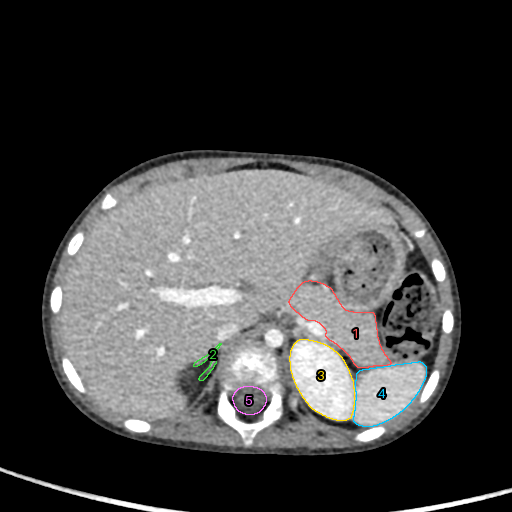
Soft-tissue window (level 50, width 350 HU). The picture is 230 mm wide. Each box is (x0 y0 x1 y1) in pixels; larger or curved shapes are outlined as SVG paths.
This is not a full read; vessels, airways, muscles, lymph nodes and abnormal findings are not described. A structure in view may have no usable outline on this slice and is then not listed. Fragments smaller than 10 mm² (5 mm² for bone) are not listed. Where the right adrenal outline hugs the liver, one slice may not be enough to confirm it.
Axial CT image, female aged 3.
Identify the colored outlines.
1: pancreas
2: right adrenal gland
3: left kidney
4: spleen
5: spinal canal
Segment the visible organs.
[{"structure": "spinal canal", "location": ["(232 386 266 414)"]},
{"structure": "liver", "location": ["outline M248 169L289 171L336 186L384 210L394 218L395 225L368 221L343 230L324 246L277 309L242 329L233 322L219 325L215 333L216 343L185 365L176 378L177 388L186 401L183 412L178 416L161 421L146 420L105 407L84 385L67 351L62 332L65 285L85 238L108 211L145 188L184 177Z"]},
{"structure": "spleen", "location": ["outline M418 361L426 366V376L415 397L402 411L373 426H362L353 421L356 399L355 380L359 370Z"]},
{"structure": "stomach", "location": ["outline M370 224L388 227L398 235L403 249L401 265L391 289L379 303L368 308H351L342 300L332 276L329 274L321 277L311 268L337 237L353 228Z"]},
{"structure": "pancreas", "location": ["outline M308 280L330 287L346 310L374 313L379 343L390 364L357 367L341 348L325 336L326 331L318 322L305 319L290 306L288 301L296 288Z"]},
{"structure": "large intestine", "location": ["outline M409 266L418 268L431 280L439 301L440 325L435 341L426 355L417 360L394 362L382 341L380 320L386 301L403 271Z"]},
{"structure": "right adrenal gland", "location": ["outline M219 343L221 344L216 352V363L207 376L203 380H199V376L209 366L212 358H208L197 366H193L194 362L209 353Z"]},
{"structure": "left adrenal gland", "location": ["(292 326 320 340)"]},
{"structure": "left kidney", "location": ["outline M299 339L323 343L336 351L344 360L354 388V405L350 418L336 420L326 417L312 409L302 397L292 377L289 361L290 350Z"]},
{"structure": "bones", "location": ["(51 289 61 310)", "(63 360 82 389)", "(68 234 82 253)", "(103 196 114 207)", "(126 420 148 431)", "outline M274 392L279 396L280 399L278 417L258 430L248 443L245 442L242 435L234 427L227 423L219 413L218 407L220 398L224 395L232 407L235 417L240 422L245 424H255L262 420L265 411L272 401Z", "outline M243 353L257 354L263 364L267 368L272 370V376L268 379H263L262 375L255 369H250L246 366L235 368V362Z", "(359 428 382 440)", "(422 373 437 399)", "(432 261 444 279)", "(442 312 453 331)"]},
{"structure": "skin surface", "location": ["outline M188 150L297 154L348 162L388 181L420 210L451 263L459 295L461 325L457 354L447 384L433 408L417 425L385 445L358 453H210L128 440L91 420L68 398L50 364L42 327L43 291L54 254L77 216L108 183L142 162Z"]}]